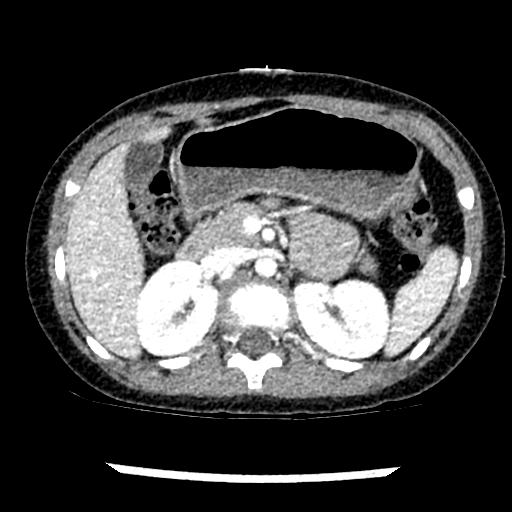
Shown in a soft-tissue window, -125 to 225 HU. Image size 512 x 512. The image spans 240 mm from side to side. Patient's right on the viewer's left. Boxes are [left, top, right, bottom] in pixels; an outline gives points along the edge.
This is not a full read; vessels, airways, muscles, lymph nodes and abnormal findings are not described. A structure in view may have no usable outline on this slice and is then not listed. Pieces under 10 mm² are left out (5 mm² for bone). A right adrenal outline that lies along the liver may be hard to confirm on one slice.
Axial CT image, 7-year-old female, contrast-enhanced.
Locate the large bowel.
Outline 158,168 165,168 169,172 181,207 180,213 173,219 180,231 180,238 174,250 168,255 157,255 144,245 130,221 125,197 127,188 142,184; outline 414,183 418,185 417,193 431,201 433,211 439,220 432,235 438,245 417,271 405,274 398,265 398,257 402,246 392,232 393,222 390,213 403,192.
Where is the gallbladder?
At [121, 139, 161, 186].
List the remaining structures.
- Vertebral canal: [242, 330, 265, 354]
- Liver: outline 125,141 128,144 121,161 119,187 125,218 135,238 144,270 135,316 137,340 143,356 136,361 106,348 85,326 72,295 67,259 68,225 80,191 98,160; [145, 127, 171, 139]; [195, 117, 221, 125]
- Spleen: outline 443,246 449,246 456,253 458,269 441,311 431,325 407,348 395,356 385,357 383,351 392,330 393,302 397,292 411,282 431,256
- Stomach: outline 292,104 380,122 403,132 415,142 418,149 416,167 385,214 378,219 365,220 293,197 251,193 188,220 182,208 175,161 182,137 199,128 217,127
- Pancreas: outline 262,198 279,198 281,204 277,209 267,213 250,214 243,218 243,230 250,237 260,240 257,247 242,244 216,245 206,237 192,230 198,222 212,218 236,203 242,201 257,202; [359, 254, 378, 277]
- Duodenum: [175, 234, 211, 261]
- Small bowel: outline 304,212 328,215 354,225 359,231 358,250 340,278 333,281 315,279 301,272 290,261 288,255 290,232 287,220
- Right kidney: outline 175,261 197,265 217,290 218,301 209,329 194,347 180,354 159,356 147,351 140,342 138,299 149,278 162,266
- Left kidney: outline 350,279 364,280 377,286 385,296 389,311 390,324 385,343 374,354 361,359 342,357 319,346 302,327 293,295 294,288 302,283 337,285
- Bone: [55, 247, 66, 280]; [66, 180, 79, 195]; [87, 336, 110, 358]; [159, 357, 189, 368]; [224, 336, 237, 342]; outline 235,353 240,353 253,361 260,359 268,353 273,353 278,356 282,361 281,365 268,368 265,371 261,379 261,387 250,388 248,387 248,380 243,371 235,366 229,367 227,364 228,360; [229, 284, 288, 328]; [303, 342, 314, 353]; [326, 358, 361, 371]; [409, 337, 430, 359]; [458, 187, 473, 209]; [458, 257, 471, 289]
- Body surface (skin): outline 247,68 340,74 409,94 444,115 467,139 485,166 499,200 507,241 499,294 489,321 472,348 444,378 426,391 400,401 348,413 244,417 166,411 119,401 97,391 70,369 42,330 26,283 26,237 40,187 61,152 95,120 134,96 181,80